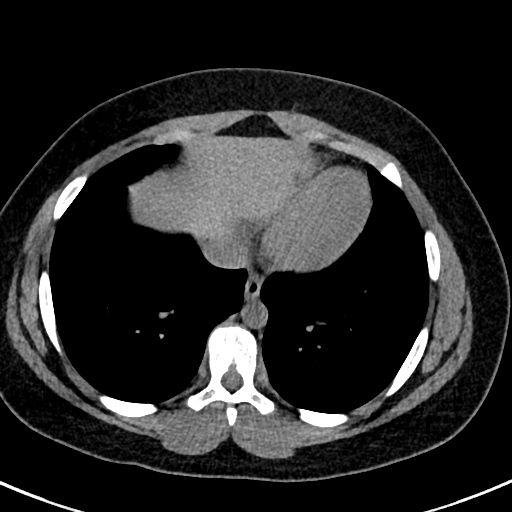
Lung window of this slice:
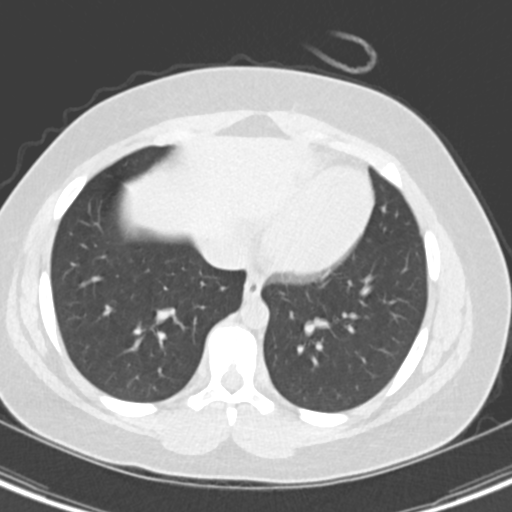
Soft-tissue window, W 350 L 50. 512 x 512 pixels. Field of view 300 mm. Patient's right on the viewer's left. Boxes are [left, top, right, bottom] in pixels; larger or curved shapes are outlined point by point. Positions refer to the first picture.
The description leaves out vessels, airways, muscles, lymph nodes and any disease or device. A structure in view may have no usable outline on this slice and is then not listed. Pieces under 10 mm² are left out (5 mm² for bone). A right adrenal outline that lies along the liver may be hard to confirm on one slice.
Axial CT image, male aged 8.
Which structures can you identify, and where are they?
[{"structure": "spinal canal", "location": ["[220, 370, 243, 391]"]},
{"structure": "right lung", "location": ["outline 166,145 175,148 168,159 125,185 123,217 132,228 143,228 162,236 186,236 212,266 243,270 246,277 241,306 211,328 205,338 201,360 189,382 162,401 143,403 119,399 101,391 70,360 56,322 50,284 50,254 60,219 97,172 139,148 with a hole 162,309 173,309 174,313 159,320 157,313"], "area": "100.6 cm²"},
{"structure": "left lung", "location": ["outline 370,167 401,191 419,225 427,265 425,314 399,368 370,399 336,413 299,407 285,399 270,380 262,352 270,313 260,291 273,274 306,276 323,270 327,273 354,245 364,231 374,205 374,192 368,176 with a hole 315,319 328,324 316,326 307,333 305,325"], "area": "83.0 cm²"},
{"structure": "heart", "location": ["outline 342,165 361,170 370,191 367,217 353,241 331,263 313,270 289,270 268,262 259,245 266,227 314,174"], "area": "27.5 cm²"},
{"structure": "esophagus", "location": ["[245, 275, 262, 298]"], "area": "1.1 cm²"},
{"structure": "liver", "location": ["outline 208,135 294,140 312,149 315,163 274,216 247,237 205,240 187,231 167,231 137,223 132,216 131,185 160,172 179,168 191,141"], "area": "47.3 cm²"},
{"structure": "bones", "location": ["outline 44,273 47,275 49,281 49,288 54,315 55,335 59,348 58,350 46,331 40,310 39,284 40,279", "outline 81,177 84,177 85,180 77,194 61,215 56,218 54,217 54,208 61,193 71,182", "outline 102,397 112,398 123,402 150,404 155,408 155,410 149,414 142,416 124,416 108,408 102,402", "outline 230,326 237,326 247,331 255,341 255,368 252,382 254,388 273,404 273,409 267,413 262,413 248,401 214,400 197,410 188,405 189,398 205,389 211,379 209,352 211,335 218,328 with a hole 232,360 236,363 236,369 241,374 244,384 231,395 219,382", "[226, 407, 236, 424]", "[300, 410, 346, 426]", "[381, 163, 400, 185]", "outline 424,329 427,331 427,340 419,361 406,380 394,392 387,394 416,339", "[425, 232, 440, 279]"]},
{"structure": "skin surface", "location": ["outline 222,67 304,72 355,84 392,99 435,135 477,200 510,272 510,333 482,404 469,422 443,444 385,467 318,481 192,477 120,465 86,455 32,430 1,403 1,204 45,151 77,119 98,104 162,78"]}]